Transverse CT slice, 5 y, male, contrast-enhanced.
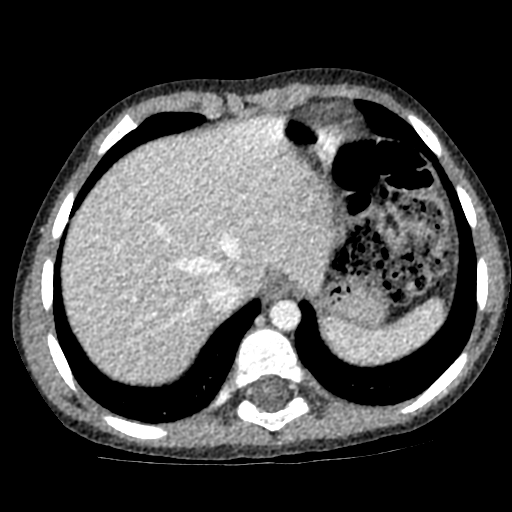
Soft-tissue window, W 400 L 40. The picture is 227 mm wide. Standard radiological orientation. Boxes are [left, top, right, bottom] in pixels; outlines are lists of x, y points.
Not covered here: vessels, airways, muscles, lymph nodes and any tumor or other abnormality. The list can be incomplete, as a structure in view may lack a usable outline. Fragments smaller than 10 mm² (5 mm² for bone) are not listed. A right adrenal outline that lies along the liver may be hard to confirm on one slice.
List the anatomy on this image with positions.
Vertebral canal: [249, 375, 290, 411]. The right lung is at outline 56,274 65,321 83,355 102,376 127,388 161,390 178,385 223,324 255,300 259,303 259,311 239,339 227,373 206,404 176,419 144,421 104,406 76,378 56,329; outline 164,112 196,114 202,118 202,121 180,131 173,131 147,139 132,147 119,156 94,181 80,201 78,201 84,185 108,151 146,119. The esophagus is at [264, 270, 294, 299]. The liver is at outline 276,114 283,116 281,128 290,144 331,192 333,231 319,285 306,289 283,268 271,267 257,287 212,329 186,366 174,377 160,383 133,384 108,375 76,335 64,302 63,253 70,227 82,203 121,158 140,146 234,120. Spleen: outline 432,298 441,299 445,304 445,316 441,324 418,346 388,361 376,364 348,361 336,354 322,335 319,323 322,316 377,328 396,321. Stomach: [321, 279, 388, 326]. Large bowel at outline 288,115 309,120 338,136 372,135 400,142 427,158 447,200 453,241 443,275 426,294 396,307 370,281 328,273 328,257 336,230 332,189 288,137 284,129. The bone is at [41, 259, 52, 309]; outline 50,334 57,342 67,362 74,385 74,389 71,388 65,382 53,361 47,341 48,335; [52, 192, 73, 238]; outline 126,115 129,116 136,125 135,127 129,130 107,149 100,153 100,146 105,138; outline 107,416 119,418 142,425 157,427 164,431 165,434 158,438 152,439 134,437 121,432 111,426 105,419; [217, 392, 227, 403]; [236, 329, 300, 386]; outline 295,398 301,398 306,404 307,410 304,413 286,422 279,429 276,430 270,430 262,425 245,421 238,414 239,406 244,401 247,401 252,404 259,412 274,413 285,409; outline 462,354 466,355 466,361 459,373 446,386 444,391 442,390 429,401 413,411 405,413 402,411 405,407 416,401; [409, 116, 441, 154]; [457, 187, 476, 226]; [477, 258, 488, 309]. Body surface (skin): outline 304,68 356,70 397,86 436,121 483,186 510,239 511,259 510,302 483,368 460,397 423,425 397,435 331,451 263,459 198,461 129,453 78,434 57,415 36,385 18,348 12,321 14,287 22,252 40,206 62,166 98,118 138,91 179,80 252,78.